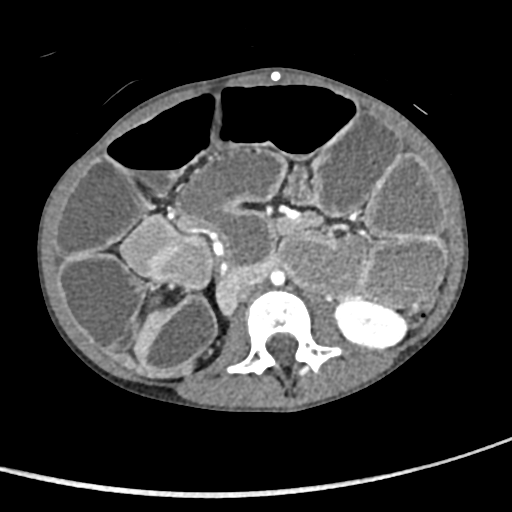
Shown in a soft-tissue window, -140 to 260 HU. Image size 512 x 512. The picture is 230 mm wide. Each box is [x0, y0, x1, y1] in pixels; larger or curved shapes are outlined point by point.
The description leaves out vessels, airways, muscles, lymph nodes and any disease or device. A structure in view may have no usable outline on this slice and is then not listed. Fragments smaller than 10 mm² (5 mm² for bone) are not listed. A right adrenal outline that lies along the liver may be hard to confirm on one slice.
Transverse CT slice, female aged 5, with contrast.
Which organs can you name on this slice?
Small intestine, large intestine, duodenum and left kidney.
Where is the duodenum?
Outline 272,255 275,256 275,262 268,274 260,281 242,284 238,288 235,296 235,309 230,314 223,313 219,308 215,294 215,288 221,279 234,270 258,266.
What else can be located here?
Small intestine: outline 294,82 329,86 353,97 363,108 395,128 401,136 402,147 427,164 439,187 447,214 439,234 446,251 446,269 439,285 422,300 403,308 363,296 329,295 294,282 284,271 276,252 258,263 233,269 224,243 214,231 190,227 184,233 202,236 211,253 211,276 200,293 209,302 214,315 216,333 212,340 192,358 166,369 146,367 129,348 98,349 74,323 58,285 61,258 54,245 54,225 58,210 77,178 112,137 192,94 230,84
Large intestine: outline 118,350 126,352 138,364 151,371 165,371 174,369 192,360 194,360 196,364 188,373 183,375 171,378 153,378 142,375 124,367 113,360 108,355 110,352; outline 433,294 437,295 433,306 422,322 416,327 410,329 404,317 405,313
Left kidney: outline 349,300 371,302 393,310 405,321 405,333 396,343 381,348 349,340 343,334 335,319 337,306 341,302
Skeleton: outline 270,291 283,291 299,299 309,316 310,334 315,343 329,348 337,347 341,352 329,357 315,372 307,363 296,359 298,341 295,336 289,332 277,331 265,341 265,348 275,362 273,365 265,368 260,374 252,371 230,373 228,367 242,362 250,353 251,340 247,320 249,308 256,299
Outer skin contour: outline 262,69 299,72 370,95 403,114 429,138 456,179 465,211 468,255 459,298 439,331 393,371 363,389 312,408 283,413 220,411 169,403 128,391 86,365 67,345 50,317 40,286 37,260 38,227 46,200 67,168 142,103 178,88